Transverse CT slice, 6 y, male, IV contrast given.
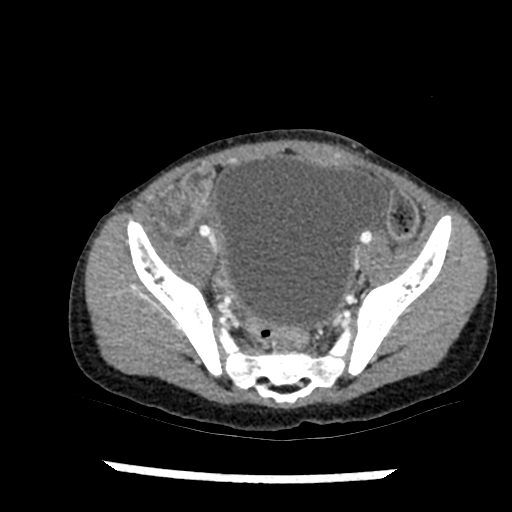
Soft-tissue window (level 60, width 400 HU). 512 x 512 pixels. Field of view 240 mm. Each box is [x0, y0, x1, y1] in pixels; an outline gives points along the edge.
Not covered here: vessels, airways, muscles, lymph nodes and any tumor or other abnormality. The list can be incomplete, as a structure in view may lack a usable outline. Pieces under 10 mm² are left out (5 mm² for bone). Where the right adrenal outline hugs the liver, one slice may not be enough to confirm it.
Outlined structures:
[{"structure": "small intestine", "location": ["outline 205,162 210,163 215,169 205,214 185,234 180,236 171,235 164,231 155,219 153,214 154,201 166,187 194,167"]},
{"structure": "large intestine", "location": ["outline 247,317 262,324 272,326 288,332 309,332 309,347 305,350 297,349 282,345 271,338 257,338 253,336 244,325 244,321", "[386, 186, 421, 242]"]},
{"structure": "urinary bladder", "location": ["outline 271,154 293,155 325,166 364,166 389,182 385,216 359,235 353,280 345,305 325,323 305,331 264,323 240,308 228,284 210,213 210,196 221,169"]},
{"structure": "bones", "location": ["outline 131,222 141,226 159,258 201,294 211,316 223,367 227,358 219,340 223,331 246,356 303,354 311,358 327,356 348,332 350,341 342,356 344,367 341,372 329,386 315,387 293,401 264,397 257,387 291,394 310,382 307,377 292,383 276,384 261,375 253,385 241,387 225,369 218,374 212,373 169,310 139,278 128,242 128,225", "outline 444,216 450,219 451,230 438,274 398,316 365,366 358,373 352,374 348,367 358,329 358,314 364,299 375,288 397,278 414,262"]},
{"structure": "skin surface", "location": ["outline 291,128 325,130 359,142 459,202 480,225 495,258 497,297 489,340 473,371 449,391 377,419 349,424 306,425 278,432 242,431 175,417 119,397 96,384 84,373 74,356 69,337 68,306 76,264 100,219 130,190 197,148 240,134"]}]